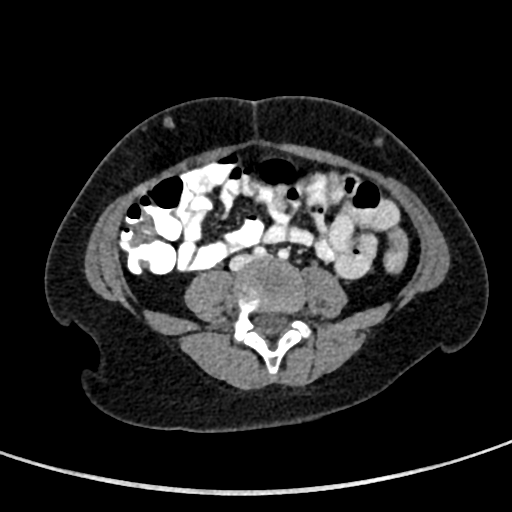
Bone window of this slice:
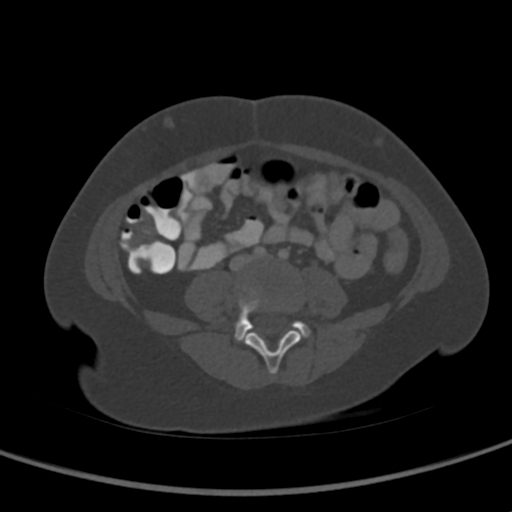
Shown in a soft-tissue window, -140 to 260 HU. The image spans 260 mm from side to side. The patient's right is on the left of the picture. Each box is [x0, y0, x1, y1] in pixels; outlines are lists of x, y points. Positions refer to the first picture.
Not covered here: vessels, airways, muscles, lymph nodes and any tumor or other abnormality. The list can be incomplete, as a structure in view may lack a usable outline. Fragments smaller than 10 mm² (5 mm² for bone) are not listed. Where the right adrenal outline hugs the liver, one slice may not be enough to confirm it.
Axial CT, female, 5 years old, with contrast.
On this slice:
The small intestine is at outline 234,151 244,165 253,166 255,176 269,187 280,184 293,186 308,173 318,171 353,173 372,180 382,194 397,205 400,221 374,233 377,239 375,257 369,269 357,279 340,276 333,262 327,265 312,246 296,242 259,243 230,253 208,269 178,270 177,250 184,241 184,228 182,220 174,212 184,192 182,174 211,164 with a hole 217,185 222,186 218,197 226,207 220,217 222,219 227,218 233,200 243,195 266,206 272,217 270,226 266,230 260,216 249,212 239,229 226,232 215,243 197,246 203,218 213,207 206,194 with a hole 301,205 313,218 317,236 290,223 with a hole 335,205 340,208 334,221 327,224 325,215. Large intestine: outline 170,175 179,175 183,182 179,202 169,212 170,216 179,221 180,234 175,240 162,236 159,240 173,247 174,265 167,273 158,274 149,269 147,260 140,259 142,271 132,273 127,265 129,254 119,246 119,235 126,210 151,186; [256, 155, 298, 185]; [382, 226, 408, 274]. Bones: outline 240,300 245,303 253,300 258,301 256,306 247,314 247,319 253,326 248,331 255,332 265,342 270,351 275,351 278,347 280,339 289,330 293,330 295,328 292,326 295,321 302,322 309,330 307,336 302,336 285,351 277,365 277,370 274,373 269,371 264,357 256,349 246,344 243,340 238,340 234,335 236,332 235,325 242,310. The skin surface is at outline 219,96 326,98 360,110 398,137 451,198 483,256 488,298 485,314 473,337 458,349 423,359 371,401 326,419 302,424 221,434 159,431 123,423 97,408 85,389 85,379 94,362 94,348 83,333 55,317 46,299 45,267 52,241 92,172 125,134 170,106.